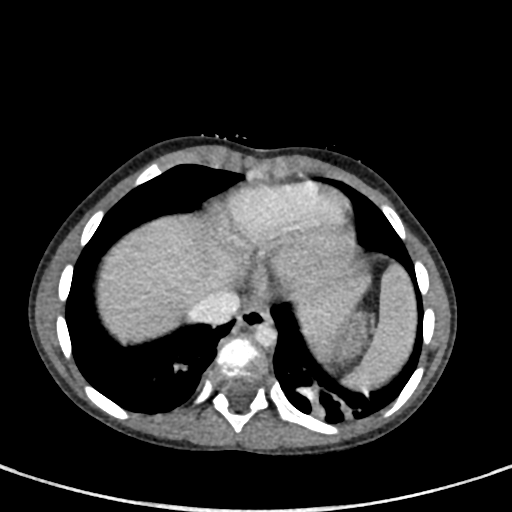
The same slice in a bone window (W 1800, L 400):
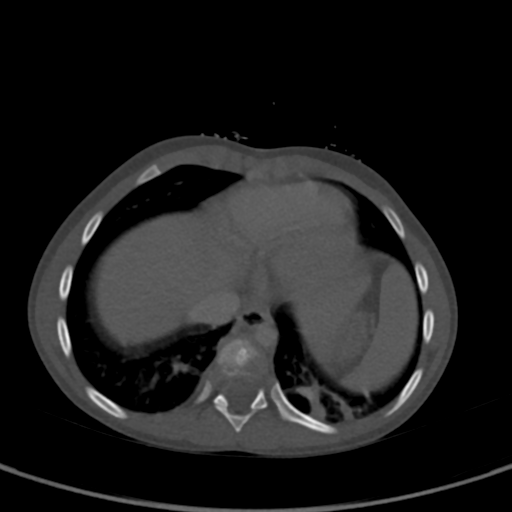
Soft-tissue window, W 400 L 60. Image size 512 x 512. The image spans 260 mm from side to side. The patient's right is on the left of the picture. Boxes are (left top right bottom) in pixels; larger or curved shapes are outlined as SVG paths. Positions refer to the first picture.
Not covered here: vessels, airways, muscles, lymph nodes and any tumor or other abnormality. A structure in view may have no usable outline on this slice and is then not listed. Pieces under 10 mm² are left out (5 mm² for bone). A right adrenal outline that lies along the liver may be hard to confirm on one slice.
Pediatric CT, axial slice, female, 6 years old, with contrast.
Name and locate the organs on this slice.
Right lung: outline M182 164L224 170L239 175V178L188 211H172L144 219L116 237L97 258L89 275L88 320L102 340L132 358L146 356L151 349L175 340L182 331L203 334L227 324L230 327L217 340L213 348L215 354L202 371L181 361L178 355L171 359L168 379L179 372L192 370L199 376L193 391L184 401L166 411H134L99 391L80 370L72 350L66 305L76 263L104 217L135 188Z; 36.6 cm²
Liver: outline M190 214L201 216L209 248L239 280L238 286L217 289L199 298L188 308L182 323L163 335L135 345L121 344L106 330L96 307L95 280L103 258L133 230L160 218Z; outline M363 257L370 262L371 281L339 326L331 345L329 364L324 368L311 353L294 307L282 292L335 276Z; 42.5 cm²
Heart: outline M288 182L323 184L347 200L355 235L354 257L342 270L303 285L270 287L245 281L229 269L212 248L205 231L206 211L213 201L230 191Z; 33.7 cm²
Spinal canal: (227 378 253 408)
Esophagus: (239 309 268 328); 1.2 cm²
Left lung: outline M280 310L290 314L301 339L303 352L308 355L307 358L314 363L318 370L336 387L363 397L368 404L372 403L374 393L383 392L402 374L416 347L417 356L414 369L399 392L390 401L370 412L367 411L368 405L366 403L361 406L351 405L340 394L320 383L311 373L308 380L302 374L299 376L303 381L302 384L284 389L274 370V355L280 336L274 318L275 313Z; outline M341 185H345L364 196L385 217L401 241L409 257L412 266L411 274L406 266L398 259L389 253L368 247L362 241L358 231V217L353 196Z; 13.4 cm²
Stomach: (332 311 367 365); 3.7 cm²
Spleen: outline M393 263L403 268L413 289L415 330L411 348L401 367L387 382L367 391H356L343 385L340 379L360 363L372 341L379 319L382 276Z; 12.2 cm²
Bones: (56 318 70 355); (58 266 71 299); (82 213 101 242); outline M87 388H92L110 400L125 413V416L123 418L115 417L99 407L88 396L86 392Z; (138 165 159 182); (199 383 211 400); outline M220 394L225 397L227 401V409L230 413L239 416L249 414L248 419L239 430H236L226 417L215 407L214 399Z; (218 339 256 375); (251 390 266 412); outline M275 384L279 386L285 398L297 410L333 427L335 431L333 433H323L284 419L281 416L271 396V391Z; (383 207 404 236); outline M418 369H420L422 373L419 382L412 393L398 408L391 413H388L396 403L412 375Z; (416 263 428 292); (424 310 433 341)
Skin surface: outline M184 136H215L257 148L307 147L344 154L379 175L425 230L445 264L453 287L455 338L437 382L423 402L398 426L365 445L318 455L275 457L242 451H180L144 443L106 425L78 406L54 380L36 349L28 318L32 282L48 244L71 212L126 161L154 144Z